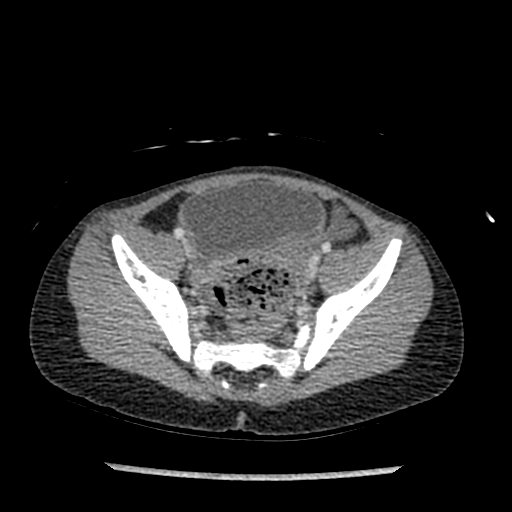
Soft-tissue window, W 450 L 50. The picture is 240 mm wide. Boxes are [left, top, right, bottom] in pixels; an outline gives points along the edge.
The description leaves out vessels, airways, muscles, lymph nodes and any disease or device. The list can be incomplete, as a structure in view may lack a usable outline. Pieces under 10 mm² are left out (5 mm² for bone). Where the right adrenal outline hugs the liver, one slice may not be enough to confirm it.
Transverse CT slice, female, 3 years old, with intravenous and oral contrast.
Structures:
- Urinary bladder: outline 260,178 312,193 320,200 323,214 306,229 282,235 250,251 221,258 198,254 184,226 182,202 204,190
- Large intestine: outline 335,203 342,203 348,208 358,221 358,230 345,241 320,241 307,256 301,290 281,333 262,337 240,332 211,307 204,293 205,280 211,271 242,256 266,250 285,238 325,226 330,222
- Skeleton: outline 117,234 123,238 136,257 148,269 176,287 187,309 187,329 190,339 189,361 182,359 173,349 162,327 124,278 112,246 112,238; outline 305,325 309,328 308,338 298,350 299,364 288,377 283,376 272,363 262,363 245,370 237,369 226,361 218,360 207,371 201,370 194,363 194,352 197,344 201,341 217,345 263,343 273,350 296,350 297,348 294,346 295,341 300,328; outline 393,239 399,239 401,244 386,284 353,317 327,353 310,369 304,369 303,363 314,338 316,314 319,308 329,297 346,292 363,279 375,267
- Outer skin contour: outline 240,165 281,166 312,174 401,216 421,231 453,284 463,324 463,353 459,369 441,393 422,403 354,425 315,433 274,436 198,431 137,419 72,395 44,376 30,346 32,305 48,262 78,222 107,202 185,177